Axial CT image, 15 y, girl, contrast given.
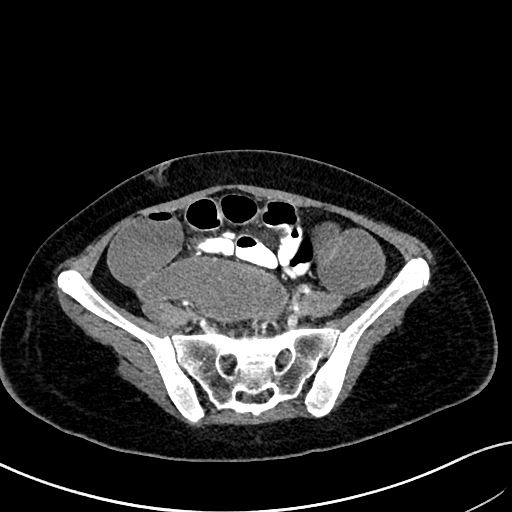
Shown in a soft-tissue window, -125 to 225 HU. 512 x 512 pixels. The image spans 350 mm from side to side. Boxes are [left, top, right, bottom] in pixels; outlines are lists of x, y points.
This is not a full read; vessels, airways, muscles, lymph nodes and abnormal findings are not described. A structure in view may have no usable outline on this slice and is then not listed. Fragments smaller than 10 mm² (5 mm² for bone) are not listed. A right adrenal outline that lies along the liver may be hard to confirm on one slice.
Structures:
The large intestine is at outline 156,210 171,211 183,233 182,246 169,264 199,255 264,270 287,290 280,317 275,320 252,318 223,322 200,313 190,300 142,302 131,287 112,275 107,264 107,252 114,234 121,227; outline 325,220 337,222 343,231 351,227 359,228 376,239 385,259 384,272 377,283 350,294 339,294 321,282 317,273 311,231 316,224. The small intestine is at outline 227,193 249,196 261,205 270,200 293,204 311,238 313,262 308,270 293,278 277,269 193,247 184,220 185,208 199,198 217,198. The bones are at outline 418,258 424,260 429,269 427,282 398,298 364,329 353,349 333,405 319,416 308,410 306,397 316,374 329,359 328,355 317,359 315,368 303,380 296,395 256,415 250,411 218,407 202,385 180,366 203,413 192,421 171,399 146,344 83,306 58,285 61,273 77,272 130,323 159,338 167,336 176,354 172,339 176,335 212,332 234,340 250,340 274,338 292,329 330,328 342,333 385,291 409,261 with a hole 285,347 292,356 277,371 273,356 with a hole 221,353 232,353 237,358 238,365 230,378 222,375 with a hole 267,387 274,390 274,395 265,404 243,404 234,398 240,389 255,392. The skin surface is at outline 221,150 270,150 325,162 381,186 434,222 469,266 493,317 497,358 486,385 461,403 365,441 264,461 173,461 124,453 62,431 18,404 0,382 0,323 39,247 74,215 128,178 173,158.